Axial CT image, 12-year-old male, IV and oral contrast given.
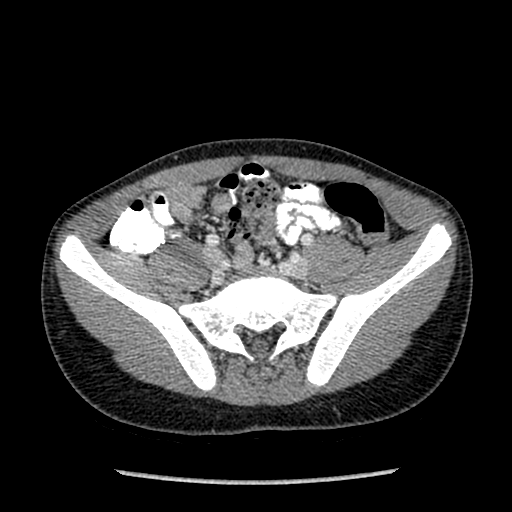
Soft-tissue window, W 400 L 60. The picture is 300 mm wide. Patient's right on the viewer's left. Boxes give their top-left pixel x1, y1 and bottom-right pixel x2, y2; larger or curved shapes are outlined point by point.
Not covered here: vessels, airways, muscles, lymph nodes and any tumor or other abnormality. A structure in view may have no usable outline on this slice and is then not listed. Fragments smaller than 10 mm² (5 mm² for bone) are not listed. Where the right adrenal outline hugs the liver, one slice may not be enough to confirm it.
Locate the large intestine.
At x1=109 y1=192 x2=164 y2=255; outline [262, 178, 273, 178, 279, 183, 280, 196, 273, 214, 273, 232, 281, 250, 280, 254, 273, 253, 261, 243, 250, 238, 233, 244, 224, 237, 222, 232, 221, 221, 224, 214, 241, 198, 248, 183]; outline [335, 180, 359, 182, 373, 191, 381, 201, 387, 216, 390, 235, 386, 241, 364, 245, 358, 237, 354, 224, 336, 214, 327, 205, 322, 197, 322, 190, 328, 183].
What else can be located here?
Small intestine: x1=150 y1=184 x2=208 y2=228; outline [247, 159, 252, 159, 258, 162, 269, 170, 271, 175, 267, 177, 255, 177, 250, 179, 246, 183, 236, 201, 228, 207, 222, 215, 215, 214, 211, 209, 210, 203, 218, 188, 217, 182]; x1=233 y1=242 x2=253 y2=268; outline [295, 180, 310, 181, 320, 188, 325, 206, 341, 219, 343, 224, 341, 228, 332, 232, 305, 230, 293, 244, 286, 243, 278, 238, 274, 215, 280, 197, 280, 190, 284, 183]
Skeleton: outline [69, 236, 77, 238, 98, 265, 118, 283, 176, 311, 185, 304, 212, 298, 235, 282, 260, 277, 282, 279, 309, 294, 328, 294, 336, 302, 324, 313, 307, 341, 278, 353, 274, 353, 276, 345, 286, 330, 281, 321, 261, 330, 238, 323, 233, 330, 247, 353, 245, 355, 212, 344, 188, 317, 182, 316, 182, 321, 207, 353, 213, 368, 214, 385, 210, 389, 202, 389, 150, 321, 63, 262, 60, 249]; outline [435, 224, 441, 225, 451, 240, 441, 257, 391, 295, 365, 320, 325, 383, 318, 385, 311, 382, 307, 372, 314, 349, 334, 316, 339, 302, 349, 294, 371, 290, 396, 274, 410, 260]
Outer skin contour: outline [237, 138, 292, 138, 327, 144, 429, 188, 457, 211, 465, 227, 471, 253, 473, 279, 469, 316, 451, 368, 441, 383, 416, 406, 390, 419, 341, 429, 184, 436, 149, 431, 111, 419, 87, 403, 68, 382, 46, 336, 40, 294, 44, 252, 55, 222, 81, 198, 149, 161, 187, 146]